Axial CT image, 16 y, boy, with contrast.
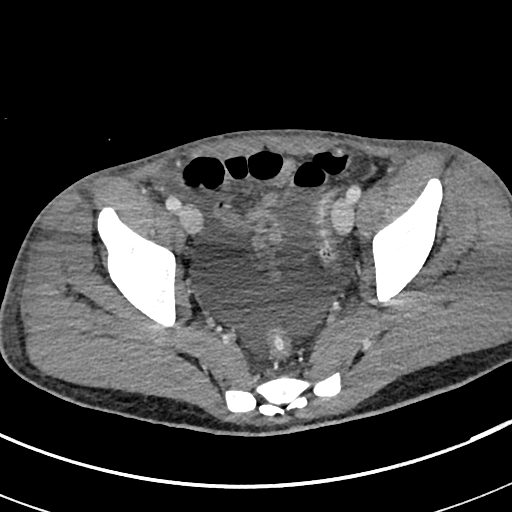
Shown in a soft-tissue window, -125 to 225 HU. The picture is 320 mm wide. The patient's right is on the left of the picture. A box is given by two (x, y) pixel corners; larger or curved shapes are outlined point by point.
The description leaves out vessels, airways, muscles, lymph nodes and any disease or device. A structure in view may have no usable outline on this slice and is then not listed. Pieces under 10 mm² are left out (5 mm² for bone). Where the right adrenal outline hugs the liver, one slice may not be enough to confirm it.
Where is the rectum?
At (266, 327)-(290, 362); 2.8 cm².
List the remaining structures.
- Small intestine: outline (261, 149) (270, 149) (295, 160) (334, 149) (346, 150) (351, 155) (346, 171) (327, 181) (313, 206) (309, 217) (311, 253) (301, 264) (286, 269) (279, 280) (271, 283) (262, 277) (252, 250) (252, 224) (229, 228) (220, 225) (210, 214) (213, 195) (185, 189) (179, 180) (182, 167) (193, 156) (212, 154) (226, 158); 47.4 cm²
- Large intestine: outline (338, 181) (344, 183) (347, 187) (332, 201) (328, 211) (328, 219) (340, 244) (341, 252) (338, 258) (330, 266) (323, 267) (318, 258) (314, 243) (311, 229) (311, 218) (322, 195); 6.3 cm²
- Bones: outline (106, 207) (110, 207) (132, 231) (173, 255) (175, 319) (172, 325) (158, 323) (138, 309) (110, 277) (108, 251) (98, 231) (98, 218); (226, 390)-(255, 412); (257, 378)-(308, 409); (259, 404)-(283, 415); (314, 373)-(340, 396); outline (433, 178) (441, 185) (442, 197) (430, 250) (417, 273) (395, 295) (386, 301) (380, 301) (376, 292) (373, 239) (380, 230) (413, 205)
- Skin surface: outline (269, 128) (327, 130) (370, 138) (444, 142) (481, 160) (510, 187) (510, 364) (462, 387) (388, 413) (289, 435) (250, 438) (211, 435) (81, 407) (32, 385) (1, 360) (1, 293) (30, 226) (56, 196) (78, 180) (104, 168) (217, 134)